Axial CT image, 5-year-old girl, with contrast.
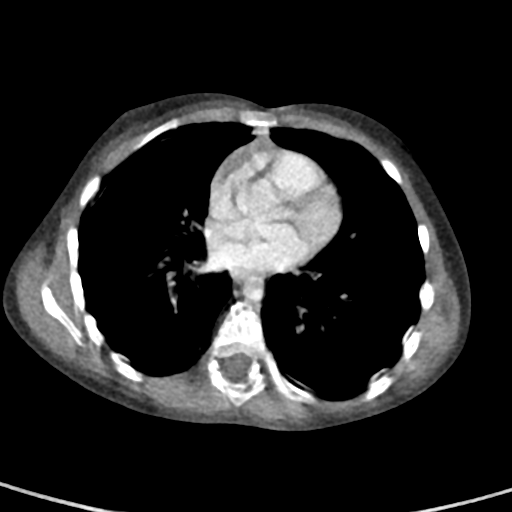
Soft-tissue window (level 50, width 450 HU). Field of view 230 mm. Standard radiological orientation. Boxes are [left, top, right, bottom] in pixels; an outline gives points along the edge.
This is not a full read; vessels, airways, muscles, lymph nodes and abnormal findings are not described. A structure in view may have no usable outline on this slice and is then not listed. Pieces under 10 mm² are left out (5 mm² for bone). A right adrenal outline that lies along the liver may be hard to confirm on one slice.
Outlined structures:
- Right lung: outline 210,123 239,124 249,138 231,149 215,167 209,181 204,217 201,220 193,217 186,207 181,211 175,236 181,240 190,233 200,233 203,238 200,252 192,258 183,257 176,268 171,267 174,261 167,254 156,264 155,270 165,270 163,277 174,313 178,311 176,278 179,274 197,286 201,282 225,278 230,284 230,294 208,335 187,362 175,369 151,373 135,367 126,355 111,346 86,305 78,269 81,221 84,213 102,195 107,186 105,180 143,147 162,134 175,136 183,126
- Left lung: outline 282,130 315,132 362,148 399,187 415,221 423,260 416,319 401,335 391,362 372,373 350,394 323,392 289,374 279,364 264,334 262,309 268,290 284,282 317,282 324,273 316,266 317,261 319,258 327,262 332,260 328,256 338,240 345,214 342,187 315,159 275,141 273,136 with a hole 299,294 311,311 304,317 308,327 301,338 295,334 292,325 296,321 295,296
- Heart: outline 250,144 283,148 306,157 327,177 339,202 339,221 329,239 308,259 283,271 263,272 236,265 216,252 210,235 210,193 216,172 235,150
- Esophagus: [239, 289, 260, 304]
- Skeleton: outline 44,285 50,290 57,305 80,333 78,339 80,343 76,341 64,324 46,310 41,293; outline 72,228 75,229 77,236 76,264 74,270 80,279 83,299 82,310 77,307 74,302 70,285 70,275 72,267 67,247 67,235 69,230; [80, 177, 98, 205]; [84, 315, 101, 345]; [112, 354, 140, 381]; outline 173,121 176,122 175,126 171,126 164,129 144,143 138,145 150,132; outline 212,360 215,360 217,362 217,370 228,383 231,385 244,385 243,388 232,388 242,393 250,392 253,388 255,382 250,380 249,373 253,363 255,362 259,366 258,372 262,376 262,389 244,400 240,405 235,406 230,401 228,395 223,393 212,383 210,371 208,369 208,365; outline 238,306 241,306 245,310 250,310 257,317 264,351 275,364 279,376 307,393 311,399 291,399 281,392 272,377 265,355 257,350 249,353 240,350 225,356 213,353 214,342 220,334 227,315; [242, 111, 275, 126]; [366, 377, 391, 399]; [382, 160, 401, 182]; [404, 329, 420, 359]; [418, 225, 429, 251]; [420, 283, 433, 309]
- Outer skin contour: outline 198,92 230,94 272,106 298,103 343,106 377,120 412,151 453,229 465,262 471,298 470,324 463,348 449,369 428,389 377,415 311,431 188,423 133,411 88,391 45,362 18,336 1,313 1,275 86,151 125,112 163,98